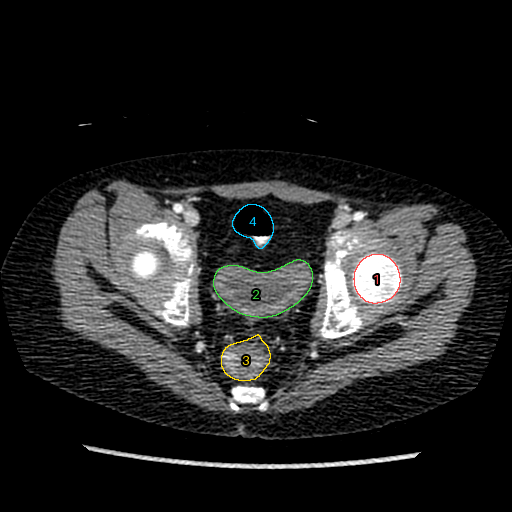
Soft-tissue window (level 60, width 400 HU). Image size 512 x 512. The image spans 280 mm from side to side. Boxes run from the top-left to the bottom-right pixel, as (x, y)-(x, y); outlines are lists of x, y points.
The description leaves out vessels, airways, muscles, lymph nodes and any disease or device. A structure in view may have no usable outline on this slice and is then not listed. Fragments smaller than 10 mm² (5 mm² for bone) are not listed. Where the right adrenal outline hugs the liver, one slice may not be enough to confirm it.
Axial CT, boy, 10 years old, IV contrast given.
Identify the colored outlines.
1: head of the left femur
2: bladder
3: rectum
4: small bowel
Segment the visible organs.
The small bowel is at outline (247, 204) (256, 204) (263, 207) (271, 217) (273, 223) (273, 232) (268, 242) (262, 248) (258, 248) (253, 240) (249, 237) (243, 236) (236, 232) (232, 226) (232, 220) (235, 214) (239, 209); area 3.9 cm². Bladder at outline (296, 259) (305, 261) (311, 268) (311, 286) (297, 303) (276, 315) (258, 317) (239, 313) (227, 305) (214, 289) (214, 275) (223, 266) (238, 265) (257, 272) (267, 272); area 12.5 cm². The rectum is at outline (257, 334) (268, 347) (270, 353) (269, 363) (255, 379) (238, 380) (227, 375) (221, 366) (221, 355) (225, 347) (230, 344) (246, 340); area 5.1 cm². The head of the left femur is at outline (371, 254) (383, 254) (389, 257) (397, 266) (400, 277) (399, 287) (395, 294) (391, 298) (377, 303) (365, 301) (360, 297) (355, 289) (353, 279) (354, 271) (359, 262); area 5.6 cm². Remaining bones at outline (161, 222) (165, 222) (167, 227) (174, 225) (176, 231) (188, 241) (191, 252) (187, 257) (175, 262) (172, 261) (166, 250) (163, 260) (165, 267) (163, 270) (164, 273) (160, 277) (149, 274) (144, 276) (139, 275) (134, 270) (132, 262) (137, 252) (135, 246) (137, 239) (148, 238) (154, 242) (160, 242) (162, 244) (164, 242) (161, 238) (159, 239) (155, 236) (142, 233) (138, 234) (136, 232) (144, 224) (158, 224); outline (186, 279) (189, 280) (189, 291) (187, 293) (191, 296) (188, 299) (189, 314) (187, 317) (187, 321) (184, 325) (174, 324) (167, 321) (162, 315) (163, 311) (166, 309) (164, 304) (168, 300) (168, 294) (175, 287) (175, 284) (178, 282) (183, 282); outline (238, 386) (247, 388) (261, 388) (263, 390) (263, 395) (258, 398) (255, 402) (242, 402) (235, 400) (232, 391) (234, 388); outline (371, 246) (377, 247) (380, 251) (363, 257) (356, 265) (351, 277) (344, 275) (347, 294) (350, 298) (349, 303) (356, 308) (355, 314) (361, 320) (361, 324) (351, 333) (332, 338) (324, 337) (321, 331) (321, 312) (327, 303) (326, 263) (333, 264) (336, 261) (336, 252) (338, 250) (345, 250) (347, 253) (339, 259) (340, 263) (337, 268) (341, 270) (353, 255) (363, 252). The body surface (skin) is at outline (208, 149) (283, 150) (350, 160) (440, 188) (488, 216) (510, 237) (510, 299) (489, 359) (473, 388) (462, 398) (432, 413) (374, 431) (315, 439) (266, 441) (200, 435) (153, 425) (70, 397) (35, 377) (24, 363) (16, 344) (1, 298) (0, 272) (1, 258) (31, 209) (55, 186) (83, 172) (137, 158).